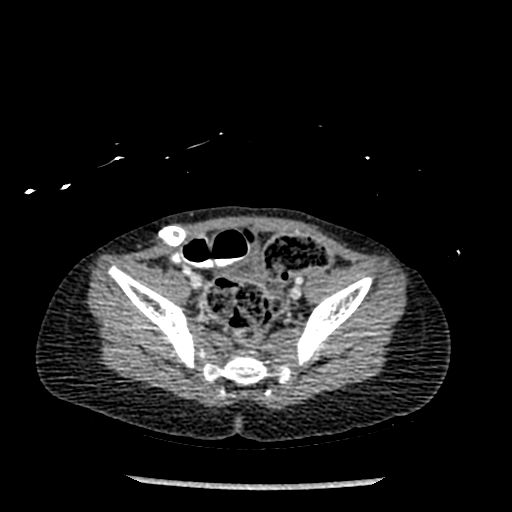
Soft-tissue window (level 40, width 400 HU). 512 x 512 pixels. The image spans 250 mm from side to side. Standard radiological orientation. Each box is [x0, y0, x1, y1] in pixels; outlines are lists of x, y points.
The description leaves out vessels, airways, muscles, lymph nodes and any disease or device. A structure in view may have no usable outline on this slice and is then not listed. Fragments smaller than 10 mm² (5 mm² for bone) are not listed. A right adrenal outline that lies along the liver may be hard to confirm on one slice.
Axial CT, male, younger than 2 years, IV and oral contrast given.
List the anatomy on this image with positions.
The small intestine is at outline 233,226 252,227 257,232 258,237 254,249 237,261 216,268 198,268 176,266 168,260 170,253 192,236 212,233; 6.5 cm². The large intestine is at outline 279,232 317,236 333,251 333,264 326,271 317,269 299,275 287,285 289,308 267,333 260,336 236,334 205,312 202,303 204,285 218,274 262,283 261,249 271,236; 17.0 cm². Urinary bladder at [231, 257, 259, 277]. Bones: outline 113,266 181,309 186,320 186,327 192,337 194,350 192,367 182,361 164,332 132,302 109,273; [204, 357, 267, 383]; [266, 390, 270, 395]; [280, 367, 289, 382]; outline 365,277 370,278 371,282 360,303 321,342 321,346 301,364 298,358 297,344 314,309 326,298. The skin surface is at outline 220,206 274,207 304,212 375,240 416,271 439,302 449,329 449,363 432,398 416,411 375,425 332,435 264,443 167,435 107,417 53,395 38,374 36,342 48,304 68,272 88,254 130,230 171,214.